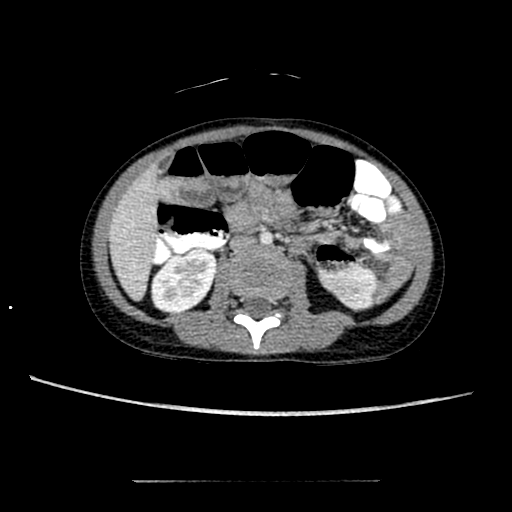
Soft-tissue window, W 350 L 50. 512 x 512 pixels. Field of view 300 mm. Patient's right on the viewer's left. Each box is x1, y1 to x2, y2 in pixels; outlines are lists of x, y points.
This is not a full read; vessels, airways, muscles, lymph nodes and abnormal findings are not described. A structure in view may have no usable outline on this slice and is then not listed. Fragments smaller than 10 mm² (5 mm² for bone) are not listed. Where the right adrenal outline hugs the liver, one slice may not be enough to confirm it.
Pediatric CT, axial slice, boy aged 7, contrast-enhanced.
Anatomy:
[{"structure": "liver", "location": ["outline [152, 162, 155, 166, 154, 238, 146, 286, 141, 298, 135, 300, 127, 293, 114, 269, 110, 254, 110, 227, 119, 200]"], "area": "area 15.2 cm²"},
{"structure": "gallbladder", "location": ["x1=157 y1=152 x2=173 y2=172"]},
{"structure": "small bowel", "location": ["outline [254, 181, 273, 190, 287, 189, 292, 202, 298, 210, 298, 219, 293, 226, 281, 232, 264, 225, 249, 233, 232, 233, 230, 222, 222, 206, 241, 199]", "outline [359, 158, 373, 164, 389, 182, 409, 217, 415, 241, 412, 273, 380, 305, 376, 302, 380, 283, 378, 274, 367, 261, 347, 247, 332, 241, 318, 241, 311, 244, 303, 256, 288, 253, 292, 235, 299, 233, 303, 223, 313, 219, 321, 223, 319, 234, 336, 229, 358, 237, 374, 233, 370, 220, 346, 205, 355, 188]"], "area": "area 32.9 cm²"},
{"structure": "large bowel", "location": ["outline [269, 129, 287, 130, 353, 154, 353, 186, 338, 213, 331, 217, 317, 216, 294, 201, 288, 186, 273, 187, 252, 179, 239, 198, 218, 201, 212, 206, 224, 216, 229, 226, 229, 238, 223, 247, 215, 250, 193, 247, 183, 254, 174, 253, 154, 266, 157, 182, 168, 171, 175, 153, 185, 146, 237, 140, 248, 133]", "outline [322, 243, 334, 244, 351, 252, 375, 274, 377, 288, 372, 297, 372, 304, 368, 309, 351, 309, 320, 282, 310, 262, 308, 250]"], "area": "area 61.8 cm²"},
{"structure": "right kidney", "location": ["outline [193, 249, 205, 250, 215, 259, 215, 271, 209, 289, 199, 302, 187, 309, 177, 312, 159, 309, 154, 304, 151, 294, 151, 285, 155, 275, 170, 258, 176, 255, 184, 256]"], "area": "area 10.4 cm²"},
{"structure": "bone", "location": ["outline [238, 314, 246, 315, 255, 322, 259, 322, 266, 317, 274, 317, 276, 314, 279, 314, 279, 324, 274, 327, 266, 329, 260, 338, 259, 346, 255, 348, 249, 330, 242, 324, 234, 321, 235, 316]"]},
{"structure": "body surface (skin)", "location": ["outline [231, 117, 304, 119, 340, 128, 382, 152, 415, 185, 437, 224, 445, 268, 435, 312, 409, 346, 385, 359, 340, 365, 253, 361, 200, 363, 139, 352, 118, 340, 100, 323, 88, 303, 80, 273, 82, 231, 96, 196, 129, 158, 149, 144, 195, 124]"]}]